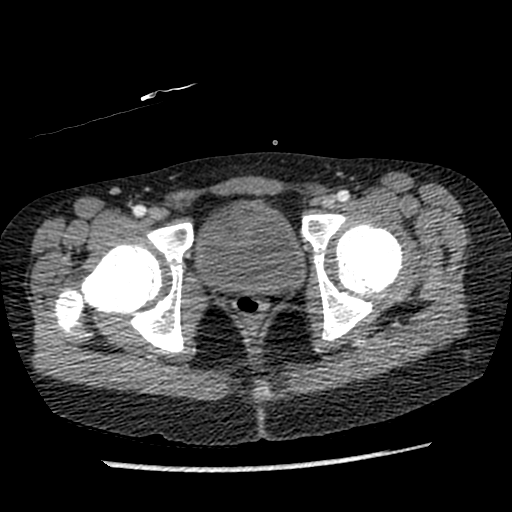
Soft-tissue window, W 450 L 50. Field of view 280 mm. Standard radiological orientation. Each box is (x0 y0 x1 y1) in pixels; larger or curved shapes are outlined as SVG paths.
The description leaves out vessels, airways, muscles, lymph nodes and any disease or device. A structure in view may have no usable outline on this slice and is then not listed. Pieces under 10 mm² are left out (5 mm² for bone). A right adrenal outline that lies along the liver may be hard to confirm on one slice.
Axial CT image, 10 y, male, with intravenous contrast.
Anatomy:
Right proximal femur at outline M123 244L141 247L156 260L161 274V285L156 296L129 313L100 311L84 301L73 326L69 329L60 327L55 313L58 296L67 289L79 291L84 280L108 252Z. Urinary bladder at outline M246 199L266 202L278 210L295 233L305 262L306 277L302 287L292 296L273 297L254 292L213 294L196 272L194 242L202 225L225 207Z. Rectum at (231 294 270 340). The left proximal femur is at outline M358 225H368L388 232L401 249V265L396 278L388 287L372 294L347 289L342 284L337 270L338 241L346 231Z. Other bones: outline M180 223H189L193 234L191 245L181 257L179 324L183 348L180 351L165 353L164 350L147 341L130 321L135 311L144 312L152 309L170 292L172 287L173 278L169 262L147 235L154 230Z; (302 214 345 251); outline M322 252L324 253V271L336 289L339 292H345L350 296L370 302L372 305L371 311L368 314L341 336L331 340L322 337L324 332L323 306L314 262V256Z. Skin surface at outline M271 151L435 164L469 178L488 196L510 226V298L495 344L479 377L458 393L394 421L292 441H262L223 449L189 447L157 437L122 438L75 425L60 417L38 390L22 359L1 298L2 228L30 202L52 192L150 172L199 158Z.